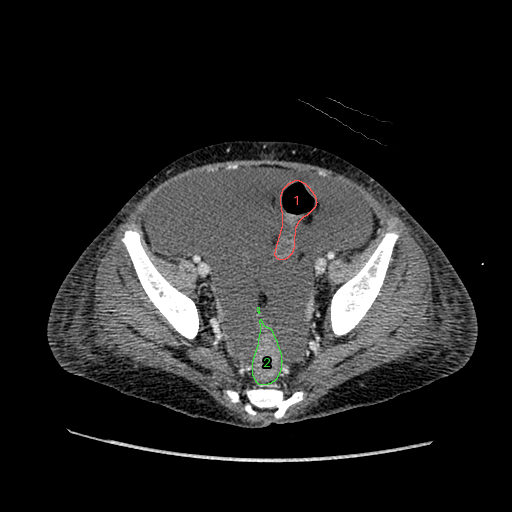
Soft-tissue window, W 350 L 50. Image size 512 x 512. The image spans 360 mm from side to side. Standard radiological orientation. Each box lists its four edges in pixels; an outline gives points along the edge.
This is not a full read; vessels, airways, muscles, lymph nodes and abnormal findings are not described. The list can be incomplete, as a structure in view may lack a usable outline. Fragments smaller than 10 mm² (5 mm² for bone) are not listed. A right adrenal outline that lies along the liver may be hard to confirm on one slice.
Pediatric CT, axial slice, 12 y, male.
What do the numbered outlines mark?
1: large bowel
2: rectum
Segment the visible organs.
Rectum: outline (260, 319) (265, 326) (272, 330) (277, 341) (282, 360) (281, 369) (277, 378) (268, 384) (258, 384) (252, 375) (252, 361) (258, 344); area 6.7 cm²
Large bowel: outline (294, 180) (299, 180) (305, 183) (315, 195) (317, 202) (315, 207) (298, 222) (295, 228) (294, 248) (292, 253) (285, 259) (278, 259) (274, 255) (274, 252) (282, 226) (280, 195) (282, 189); area 9.1 cm²
Bone: outline (127, 231) (134, 231) (139, 235) (141, 246) (160, 275) (172, 287) (194, 303) (198, 315) (198, 330) (192, 338) (182, 335) (149, 298) (123, 241); left=228, top=391, right=238, bottom=402; left=246, top=406, right=255, bottom=414; outline (252, 390) (279, 391) (282, 394) (281, 396) (283, 401) (289, 399) (297, 392) (300, 392) (302, 394) (302, 398) (289, 405) (283, 414) (277, 417) (275, 413) (279, 409) (276, 405) (269, 407) (259, 407) (251, 401) (248, 396) (248, 392); outline (389, 233) (395, 234) (397, 237) (378, 294) (361, 319) (349, 331) (338, 335) (331, 325) (331, 301) (335, 293) (366, 264) (386, 234)
Body surface (skin): outline (231, 141) (283, 141) (313, 146) (344, 159) (384, 187) (438, 245) (471, 299) (477, 336) (465, 364) (449, 375) (380, 403) (259, 428) (237, 427) (184, 415) (64, 369) (48, 343) (48, 318) (63, 280) (80, 255) (126, 202) (160, 170) (190, 152)